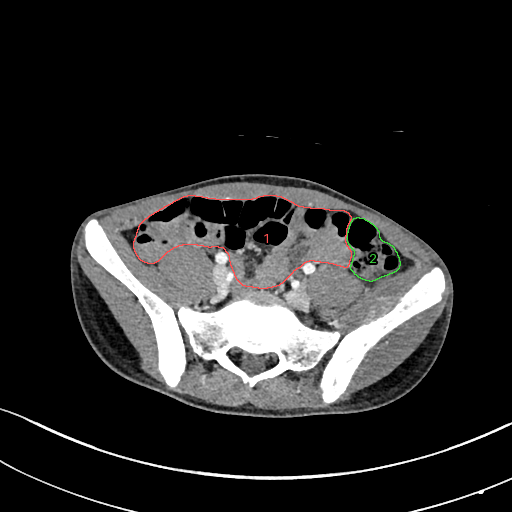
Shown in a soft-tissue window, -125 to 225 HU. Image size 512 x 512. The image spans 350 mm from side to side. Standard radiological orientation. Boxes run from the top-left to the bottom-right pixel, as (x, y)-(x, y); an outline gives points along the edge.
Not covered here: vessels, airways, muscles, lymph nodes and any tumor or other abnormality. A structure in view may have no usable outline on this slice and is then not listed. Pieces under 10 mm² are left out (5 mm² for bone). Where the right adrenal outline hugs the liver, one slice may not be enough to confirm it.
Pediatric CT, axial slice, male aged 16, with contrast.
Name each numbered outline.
1: small intestine
2: large intestine
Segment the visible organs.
| Structure | Location |
|---|---|
| Small intestine | outline (187, 195) (216, 199) (276, 195) (299, 206) (344, 210) (351, 216) (345, 236) (351, 251) (349, 264) (343, 267) (310, 260) (279, 285) (258, 288) (242, 285) (236, 279) (229, 256) (222, 247) (183, 244) (154, 263) (140, 260) (133, 248) (139, 224) (149, 215); 61.9 cm² |
| Large intestine | (346, 217)-(400, 281); 10.8 cm² |
| Bones | outline (91, 220) (95, 220) (101, 227) (131, 274) (173, 310) (185, 353) (185, 365) (176, 385) (170, 386) (158, 367) (158, 348) (152, 321) (138, 297) (97, 262) (88, 251) (85, 227); outline (241, 300) (257, 306) (281, 306) (307, 328) (337, 332) (339, 337) (309, 369) (286, 369) (251, 386) (217, 360) (195, 352) (178, 317) (182, 307) (194, 312) (212, 313) with a hole (235, 345) (254, 353) (275, 352) (279, 363) (270, 370) (248, 377) (225, 355); outline (434, 268) (438, 268) (444, 277) (440, 300) (383, 335) (365, 352) (343, 392) (331, 402) (324, 401) (322, 396) (324, 391) (321, 387) (324, 370) (344, 337) (390, 312) (422, 277) |
| Skin surface | outline (237, 174) (291, 176) (327, 186) (393, 220) (420, 238) (440, 257) (451, 278) (453, 290) (449, 324) (435, 361) (413, 388) (385, 405) (365, 411) (297, 417) (233, 415) (200, 409) (134, 383) (112, 370) (97, 355) (80, 324) (70, 277) (72, 245) (82, 223) (106, 208) |